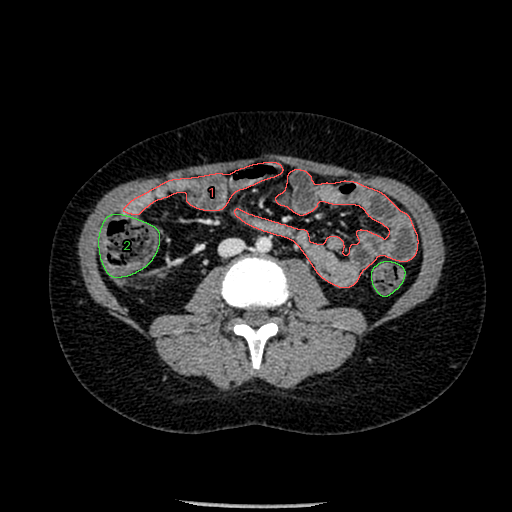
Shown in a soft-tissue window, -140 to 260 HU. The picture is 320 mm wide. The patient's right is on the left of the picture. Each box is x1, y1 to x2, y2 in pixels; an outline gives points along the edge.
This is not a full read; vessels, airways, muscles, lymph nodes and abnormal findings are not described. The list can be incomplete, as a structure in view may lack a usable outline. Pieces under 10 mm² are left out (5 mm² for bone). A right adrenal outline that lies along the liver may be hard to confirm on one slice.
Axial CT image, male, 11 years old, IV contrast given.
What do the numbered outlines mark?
1: small intestine
2: large intestine
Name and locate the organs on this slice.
Large intestine at outline [111, 214, 122, 214, 136, 218, 154, 226, 159, 232, 159, 245, 152, 260, 142, 269, 127, 276, 113, 277, 109, 275, 100, 259, 99, 232, 103, 221]; outline [383, 261, 395, 262, 401, 265, 405, 271, 402, 283, 397, 289, 387, 296, 380, 295, 374, 288, 371, 280, 371, 271, 373, 267]. The small intestine is at outline [263, 162, 276, 162, 281, 165, 283, 170, 274, 177, 236, 191, 222, 209, 196, 208, 186, 201, 184, 192, 177, 192, 154, 201, 139, 214, 123, 211, 123, 208, 131, 200, 168, 180, 215, 173, 229, 174, 240, 168]; outline [294, 169, 306, 171, 315, 184, 353, 181, 384, 194, 409, 216, 418, 240, 415, 255, 407, 261, 380, 255, 362, 271, 353, 285, 339, 287, 322, 278, 292, 240, 253, 227, 235, 215, 234, 210, 238, 208, 304, 229, 309, 240, 317, 244, 322, 244, 329, 236, 337, 236, 343, 241, 342, 252, 345, 255, 350, 245, 359, 241, 357, 230, 367, 230, 384, 239, 388, 235, 388, 229, 358, 205, 320, 201, 312, 211, 299, 215, 278, 204, 275, 197, 285, 189, 287, 175]. Bones: outline [246, 258, 269, 260, 281, 269, 285, 278, 285, 291, 287, 294, 283, 302, 275, 305, 251, 303, 239, 307, 226, 301, 222, 295, 222, 283, 226, 274, 234, 264]; outline [268, 323, 274, 323, 277, 326, 277, 331, 266, 339, 263, 346, 259, 367, 256, 368, 252, 364, 252, 357, 247, 340, 242, 335, 237, 334, 233, 329, 234, 326, 237, 324, 245, 324, 256, 333, 263, 325]. Skin surface at outline [235, 111, 308, 112, 380, 134, 424, 162, 461, 204, 483, 262, 486, 286, 483, 322, 475, 348, 460, 375, 422, 409, 374, 429, 340, 435, 309, 435, 255, 425, 206, 433, 173, 433, 147, 427, 116, 413, 91, 395, 73, 374, 56, 336, 48, 292, 52, 241, 66, 206, 100, 167, 130, 146, 190, 122].